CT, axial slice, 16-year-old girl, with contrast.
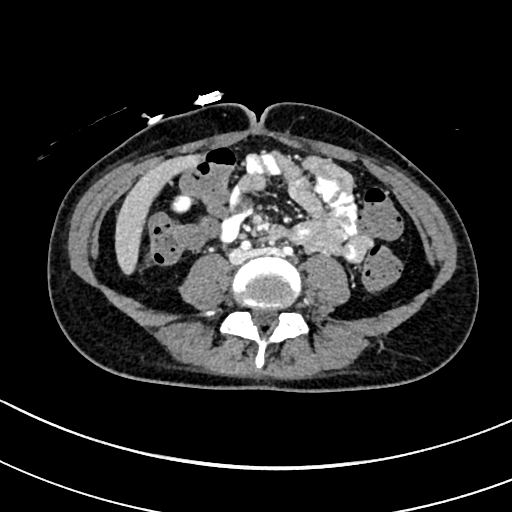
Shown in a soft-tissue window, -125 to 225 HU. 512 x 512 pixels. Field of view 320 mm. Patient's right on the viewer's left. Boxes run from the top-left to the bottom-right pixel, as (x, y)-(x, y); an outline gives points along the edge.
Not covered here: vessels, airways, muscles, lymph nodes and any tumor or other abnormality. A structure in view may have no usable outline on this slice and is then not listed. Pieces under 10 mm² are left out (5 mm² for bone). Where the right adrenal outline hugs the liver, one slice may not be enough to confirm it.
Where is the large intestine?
Outline (222, 145) (233, 149) (237, 162) (228, 181) (228, 216) (220, 225) (219, 234) (210, 239) (199, 252) (185, 249) (171, 265) (158, 264) (145, 268) (142, 259) (151, 245) (147, 221) (152, 214) (162, 211) (180, 225) (194, 224) (207, 215) (208, 209) (199, 197) (179, 191) (178, 179) (184, 171) (200, 163) (209, 149); outline (376, 185) (380, 186) (385, 191) (403, 218) (403, 230) (401, 234) (393, 240) (385, 240) (364, 234) (358, 228) (358, 212) (365, 190) (368, 186); outline (377, 243) (384, 245) (395, 254) (405, 265) (405, 268) (402, 275) (385, 290) (379, 293) (370, 293) (362, 284) (361, 271) (369, 248).
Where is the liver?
Outline (191, 154) (199, 154) (201, 158) (173, 175) (151, 200) (141, 230) (135, 267) (130, 274) (125, 273) (116, 256) (115, 231) (116, 220) (124, 200) (136, 183) (152, 169) (171, 158).
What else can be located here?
Small intestine: outline (178, 194) (191, 196) (196, 199) (197, 203) (191, 205) (189, 209) (184, 213) (176, 213) (171, 210) (169, 206) (173, 197); outline (272, 150) (278, 150) (292, 161) (311, 156) (325, 158) (353, 176) (357, 230) (373, 240) (360, 263) (322, 251) (306, 253) (301, 245) (285, 238) (258, 241) (270, 231) (272, 224) (290, 228) (307, 216) (306, 210) (288, 193) (281, 174) (268, 175) (261, 191) (246, 193) (253, 201) (253, 211) (240, 223) (232, 241) (220, 241) (221, 227) (229, 217) (232, 188) (246, 171) (246, 155) (265, 154)
Bones: outline (234, 312) (247, 312) (250, 315) (252, 324) (257, 329) (259, 339) (266, 343) (263, 354) (263, 363) (260, 367) (257, 367) (256, 365) (256, 357) (259, 349) (259, 344) (257, 341) (240, 335) (223, 332) (220, 330) (222, 324) (227, 317); outline (260, 257) (278, 257) (289, 263) (298, 273) (300, 279) (299, 290) (296, 292) (291, 287) (289, 282) (285, 280) (284, 277) (281, 275) (275, 273) (261, 273) (250, 279) (245, 284) (245, 288) (243, 290) (235, 291) (233, 286) (235, 283) (235, 278) (240, 269) (250, 261); (244, 299)-(263, 305); outline (282, 313) (299, 314) (307, 327) (307, 331) (305, 333) (300, 333) (294, 337) (287, 337) (280, 341) (271, 341) (270, 338) (280, 322) (279, 316)
Skin surface: outline (224, 101) (238, 104) (256, 116) (282, 102) (312, 104) (342, 114) (384, 140) (445, 195) (459, 215) (473, 249) (479, 299) (465, 342) (444, 365) (415, 381) (378, 389) (326, 393) (264, 388) (199, 389) (149, 383) (111, 373) (87, 359) (70, 342) (52, 309) (46, 277) (50, 235) (66, 193) (93, 164) (146, 125)